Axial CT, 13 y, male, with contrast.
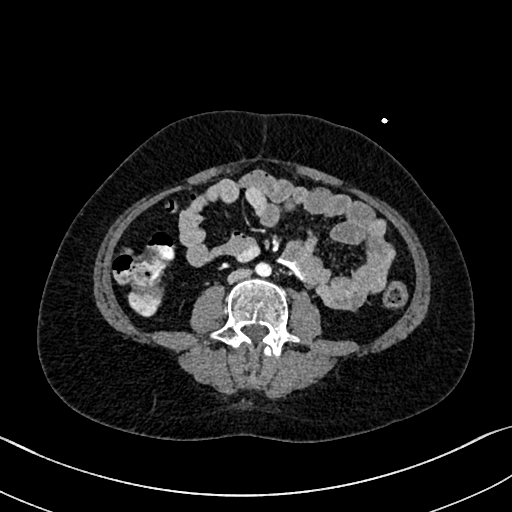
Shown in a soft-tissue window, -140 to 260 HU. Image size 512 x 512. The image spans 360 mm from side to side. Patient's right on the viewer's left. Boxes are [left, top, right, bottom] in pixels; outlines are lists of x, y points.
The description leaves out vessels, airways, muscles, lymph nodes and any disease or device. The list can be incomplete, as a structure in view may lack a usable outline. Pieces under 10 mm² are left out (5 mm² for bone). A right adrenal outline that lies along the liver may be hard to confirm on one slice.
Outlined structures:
The large intestine is at outline 158,230 163,230 173,237 176,250 163,276 163,290 159,306 153,315 143,316 128,303 130,289 127,286 122,287 114,281 110,265 121,246 127,246 138,254 150,234; outline 165,197 174,198 177,201 177,211 175,213 168,213 164,210 163,199; [188, 192, 197, 201]; outline 394,281 400,282 405,286 408,293 408,298 402,306 390,308 384,306 382,298 384,291 388,285. The small intestine is at outline 258,169 275,178 289,180 296,187 311,190 319,187 334,194 348,195 371,206 378,218 385,219 383,238 395,250 385,287 369,295 352,311 326,306 293,270 276,260 289,240 300,238 304,241 307,238 305,231 310,229 317,237 313,255 322,260 331,275 353,275 367,261 365,242 347,244 330,236 332,228 347,219 346,214 326,216 312,213 300,202 292,210 282,211 278,221 267,227 245,196 244,187 238,189 235,200 224,202 218,198 201,210 199,214 203,220 200,226 206,234 203,244 211,250 224,244 237,229 256,241 260,253 244,262 233,255 219,255 193,267 186,259 187,247 178,238 180,211 212,184 224,179 238,181 248,172. The bones are at outline 248,280 268,282 283,292 287,309 285,328 296,340 286,340 277,355 265,353 267,345 264,338 269,333 269,328 261,323 244,324 240,330 249,341 242,342 236,347 213,335 225,326 229,318 228,297 230,293 236,286. The skin surface is at outline 220,110 302,114 355,130 397,160 438,209 457,241 467,268 473,297 474,328 471,354 463,374 454,388 432,408 366,435 324,443 291,443 251,435 175,441 127,433 93,421 67,405 51,387 38,355 38,314 50,268 74,218 114,170 155,133 183,118.